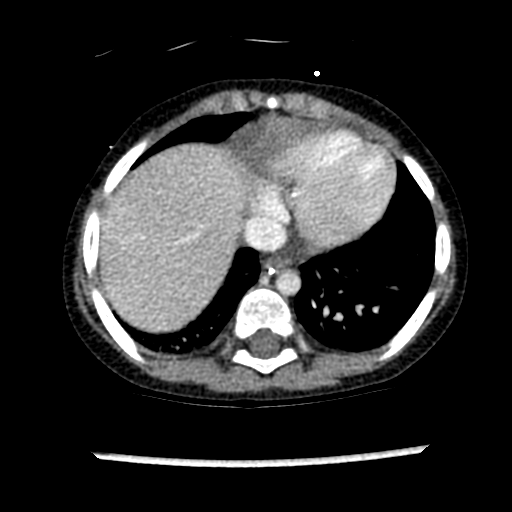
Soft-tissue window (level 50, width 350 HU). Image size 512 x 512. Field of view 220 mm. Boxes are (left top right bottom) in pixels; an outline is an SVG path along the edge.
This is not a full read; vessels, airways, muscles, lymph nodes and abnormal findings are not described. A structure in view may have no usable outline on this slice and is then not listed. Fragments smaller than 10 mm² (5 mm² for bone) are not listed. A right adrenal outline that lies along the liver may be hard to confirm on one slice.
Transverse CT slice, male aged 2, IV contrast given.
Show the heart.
Outline M278 116L338 124L363 134L389 151L395 164L393 191L384 212L369 229L350 241L322 246L283 237L262 223L244 189L232 156L231 143L253 122Z.
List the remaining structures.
- Spinal canal: (250 330 279 356)
- Right lung: outline M240 112L245 114V120L222 139L186 140L173 143L155 151L152 150L168 135L192 120L205 116H222Z; outline M245 248L254 251L257 256L259 266L257 278L240 296L231 315L218 332L212 338L207 339L204 336V327L201 317L226 284L237 253Z
- Left lung: outline M303 290L309 298V305L311 309L315 313V317L312 322L319 330L318 334L316 335L312 333L300 320L296 311V298Z; outline M399 165L408 172L431 211L433 264L427 286L413 310L399 323L388 319L386 323L390 327L381 328L387 335L378 342L364 332L367 312L384 319L381 312L384 304L377 298L371 304L361 299L350 302L346 309L342 305L335 308L329 299L324 300L327 286L336 284L335 293L344 296L350 289L343 282L352 285L353 276L362 271L358 256L387 216L398 188Z with a hole M386 283H397L404 291L397 295L384 290L382 287Z; (326 321 341 337); (345 311 361 339)
- Esophagus: (263 262 279 279)
- Liver: outline M191 144L217 145L229 152L249 204L245 232L219 287L201 311L177 329L146 331L123 318L104 290L99 267L102 209L115 188L144 162L164 151Z
- Bones: (83 213 99 272); outline M95 290L99 293L116 321L133 342L135 350L141 359L138 360L126 352L113 338L106 328L94 303L92 293Z; outline M142 143H145V145L141 152L116 185L110 191L107 192L105 190L106 181L114 167L130 150Z; outline M285 349H291L296 356L293 359L275 367L267 373H264L250 365L240 363L233 359L234 356L240 350L246 351L253 358L269 359L277 357Z; (236 289 291 337); outline M431 292H433L434 294L431 306L414 334L396 352L387 357H383L385 353L390 349L393 339L406 324L424 298Z; (404 156 433 198); (435 225 450 272)
- Skin surface: outline M236 78L308 80L342 86L371 96L411 128L447 176L459 203L467 237L465 288L459 308L441 337L398 376L352 391L303 399H192L151 391L126 381L106 367L74 329L63 294V249L76 202L96 167L126 128L152 106L190 88Z